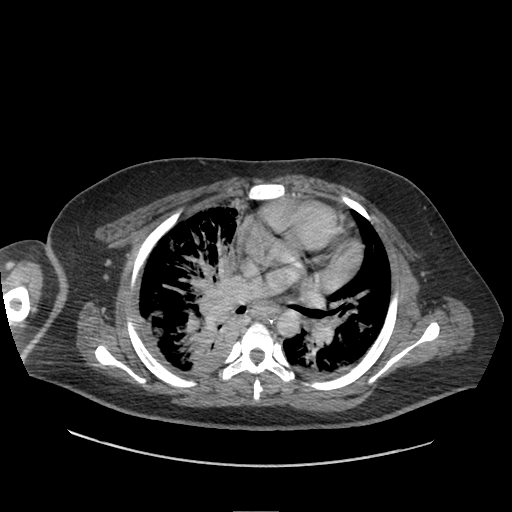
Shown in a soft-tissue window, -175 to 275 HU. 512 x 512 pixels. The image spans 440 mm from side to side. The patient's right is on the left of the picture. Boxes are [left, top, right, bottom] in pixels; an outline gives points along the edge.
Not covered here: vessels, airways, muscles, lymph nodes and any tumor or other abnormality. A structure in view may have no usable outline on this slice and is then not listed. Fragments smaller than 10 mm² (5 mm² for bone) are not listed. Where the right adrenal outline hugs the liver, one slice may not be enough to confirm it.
Axial CT image, boy, 15 years old, IV and oral contrast given.
Outlined structures:
Spinal canal: [249, 348, 264, 361]
Right lung: outline 218,207 232,208 236,212 231,238 223,237 219,226 213,241 202,232 197,255 183,255 186,262 177,266 185,271 185,276 178,280 186,287 174,289 184,297 187,304 195,307 185,310 187,319 175,328 181,336 174,342 177,352 181,354 178,366 166,358 158,344 162,332 152,324 152,319 161,318 163,313 155,309 144,316 140,311 142,276 152,251 177,224 199,212 with a hole 193,232 200,238 199,246 193,241
Left lung: [283, 334, 305, 365]; outline 354,213 362,216 373,227 387,254 390,273 389,302 383,323 364,353 351,362 326,370 318,366 317,353 332,342 336,329 356,311 343,308 356,303 352,297 335,301 329,299 355,276 364,258 365,245
Heart: outline 286,197 320,200 341,211 355,224 361,238 362,253 355,273 327,293 319,306 297,301 295,289 239,300 224,284 236,266 238,233 245,220 265,203
Esophagus: [262, 314, 276, 326]
Bones: [4, 286, 30, 322]; outline 100,345 102,345 116,360 122,363 145,381 142,383 139,382 121,367 101,363 95,356 95,350; outline 129,322 133,326 133,329 144,347 158,363 170,373 182,380 192,382 194,385 186,387 174,386 154,374 140,359 131,342 128,333; outline 175,214 178,214 176,220 151,247 139,267 135,279 132,283 134,262 142,244 159,225; outline 254,324 263,326 268,332 272,342 280,346 281,352 287,362 286,366 283,364 280,365 286,371 293,374 292,379 285,381 267,368 260,372 251,372 246,369 227,379 222,377 223,371 233,363 232,361 226,361 233,345 236,342 240,343 244,334 with a hole 254,348 260,348 265,353 264,359 257,366 249,357 250,351; [250, 184, 283, 199]; [254, 380, 261, 399]; outline 394,298 396,298 397,300 394,327 382,352 369,368 358,378 344,386 333,389 317,389 313,387 312,384 314,383 328,382 344,376 362,361 378,338 384,326 390,305; outline 344,197 357,202 365,210 369,218 350,207 343,200; outline 432,322 435,322 439,327 439,332 435,338 415,345 373,381 371,382 369,380 383,368 391,358 407,347 413,345 423,335 427,327
Skin surface: outline 188,157 234,160 341,158 384,168 412,182 439,212 501,310 497,339 477,382 468,389 371,425 342,429 247,431 196,427 126,415 34,377 20,355 4,308 0,247 43,238 73,197 119,170 153,160